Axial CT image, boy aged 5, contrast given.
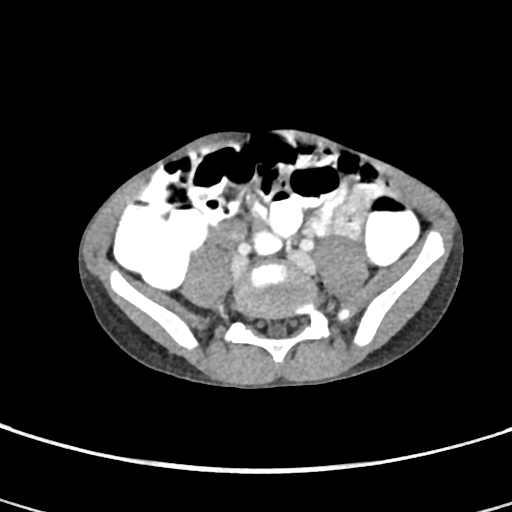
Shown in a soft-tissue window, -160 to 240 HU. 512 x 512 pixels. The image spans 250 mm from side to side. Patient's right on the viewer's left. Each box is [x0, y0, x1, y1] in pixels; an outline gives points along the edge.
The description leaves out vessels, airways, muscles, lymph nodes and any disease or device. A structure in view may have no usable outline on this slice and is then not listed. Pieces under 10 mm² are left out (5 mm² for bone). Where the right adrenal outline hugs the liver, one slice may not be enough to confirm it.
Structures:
- Small intestine: outline 262,134 290,136 333,146 337,149 335,162 295,166 289,172 289,184 277,189 269,199 266,226 233,248 214,245 207,240 209,225 198,207 193,185 179,163 171,159 187,150; outline 382,174 397,187 404,198 401,199 389,193 379,193 373,196 365,211 363,238 360,242 341,235 308,237 302,234 306,212 318,208 338,193 347,183 374,185 380,181
- Large intestine: outline 170,161 179,165 191,184 207,232 204,241 189,254 181,284 173,290 163,290 122,267 114,257 113,242 125,206 158,167; outline 340,152 356,155 375,167 379,171 378,181 345,182 336,193 317,207 303,212 301,225 279,251 269,255 257,255 252,248 252,236 269,225 272,196 277,191 290,187 291,172 306,165 334,166; outline 382,194 392,196 403,202 416,216 420,231 417,239 399,257 387,265 379,266 367,257 364,236 365,219 370,203 376,196
- Skeleton: outline 115,270 142,295 176,315 188,328 196,341 196,345 191,348 180,345 150,315 118,294 112,288 110,280 111,274; outline 308,304 311,304 313,308 326,319 328,334 319,338 306,338 297,341 285,353 281,361 275,361 273,356 261,346 250,343 233,342 225,337 230,327 239,322 258,338 270,340 294,338 311,323 311,315 309,313 299,313 296,311 298,308; outline 269,264 276,264 279,266 283,266 285,268 285,275 283,279 275,283 271,282 259,286 254,285 251,278 253,270 260,266 266,266; [338, 309, 350, 319]; outline 431,232 437,232 441,237 443,253 396,298 384,314 370,341 364,345 359,345 354,339 368,306 376,297 399,280 412,266
- Outer skin contour: outline 285,128 325,132 388,160 428,184 449,205 461,231 463,261 457,286 443,316 418,345 398,359 366,373 315,385 261,389 222,387 181,379 143,365 121,349 102,328 82,286 78,254 90,219 123,182 197,138 216,132 277,131